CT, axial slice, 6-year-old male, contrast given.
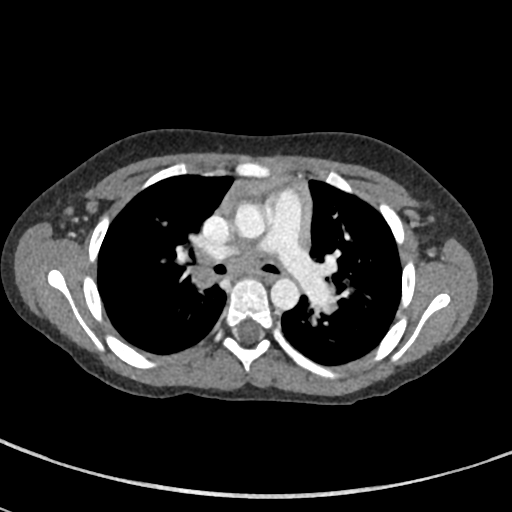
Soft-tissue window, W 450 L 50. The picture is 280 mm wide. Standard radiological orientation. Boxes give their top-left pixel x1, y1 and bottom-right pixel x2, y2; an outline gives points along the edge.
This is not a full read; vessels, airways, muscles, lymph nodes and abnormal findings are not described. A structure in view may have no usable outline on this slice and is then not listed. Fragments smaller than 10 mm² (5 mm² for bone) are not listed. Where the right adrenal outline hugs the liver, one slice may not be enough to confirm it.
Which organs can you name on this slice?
Right lung, thymus, vertebral canal, esophagus and left lung.
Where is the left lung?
Outline [313, 179, 355, 194, 376, 208, 391, 230, 402, 266, 400, 302, 389, 329, 371, 352, 339, 366, 321, 365, 303, 355, 287, 341, 280, 325, 281, 315, 301, 296, 307, 298, 317, 314, 329, 312, 337, 298, 331, 281, 337, 269, 335, 259, 329, 255, 322, 261, 316, 261, 309, 254, 311, 198, 308, 183].
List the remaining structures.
Right lung: outline [176, 176, 226, 176, 231, 180, 211, 213, 195, 231, 186, 232, 182, 243, 173, 247, 174, 256, 160, 255, 157, 259, 160, 264, 174, 264, 182, 268, 178, 284, 187, 279, 203, 297, 215, 286, 224, 293, 225, 302, 215, 322, 199, 340, 175, 351, 156, 353, 129, 341, 112, 322, 98, 288, 98, 258, 108, 229, 131, 201, 147, 188] with a hole [156, 216, 166, 219, 168, 227, 163, 228, 156, 222, 153, 219]
Thymus: outline [274, 176, 299, 178, 306, 183, 309, 189, 311, 199, 311, 218, 309, 239, 306, 246, 301, 245, 299, 242, 302, 223, 302, 202, 300, 194, 298, 190, 287, 181, 275, 185, 259, 197, 237, 198, 233, 202, 227, 215, 225, 215, 220, 209, 221, 202, 237, 180, 264, 180]
Vertebral canal: x1=238 y1=318 x2=259 y2=343
Esophagus: x1=251 y1=274 x2=272 y2=283
Bone: outline [54, 269, 57, 270, 63, 276, 66, 287, 77, 312, 84, 323, 97, 338, 102, 346, 102, 349, 100, 349, 95, 344, 78, 321, 72, 306, 66, 296, 59, 289, 52, 286, 48, 282, 48, 274]; x1=83 y1=277 x2=101 y2=320; outline [105, 218, 108, 221, 107, 228, 97, 253, 92, 261, 89, 257, 90, 240, 95, 228]; outline [109, 336, 119, 340, 141, 355, 147, 361, 152, 363, 153, 365, 146, 368, 140, 368, 124, 361, 108, 345, 106, 339]; outline [181, 164, 183, 164, 185, 167, 184, 173, 181, 172, 169, 175, 144, 186, 146, 182, 155, 174, 162, 170]; outline [226, 338, 231, 338, 244, 350, 254, 350, 262, 340, 267, 340, 269, 344, 262, 353, 249, 363, 249, 368, 247, 370, 244, 366, 244, 363, 224, 344]; x1=228 y1=280 x2=271 y2=327; x1=238 y1=164 x2=267 y2=176; outline [275, 330, 279, 332, 284, 341, 298, 354, 313, 364, 329, 371, 333, 374, 333, 376, 330, 377, 320, 375, 300, 365, 285, 350, 275, 337]; x1=326 y1=172 x2=351 y2=191; outline [402, 319, 405, 319, 405, 328, 399, 340, 385, 356, 380, 359, 376, 359, 375, 358, 377, 352, 383, 339, 390, 329]; outline [381, 205, 387, 206, 394, 212, 399, 219, 404, 234, 403, 240, 401, 242, 397, 241, 391, 227, 380, 210]; outline [442, 293, 446, 293, 449, 296, 450, 300, 447, 305, 434, 311, 425, 320, 415, 339, 405, 351, 397, 359, 394, 360, 393, 356, 405, 345, 412, 336, 421, 317, 432, 300]; x1=402 y1=263 x2=415 y2=306
Body surface (skin): outline [166, 128, 250, 135, 347, 132, 375, 138, 397, 148, 432, 175, 459, 202, 474, 223, 492, 274, 491, 298, 485, 314, 473, 331, 436, 367, 389, 393, 353, 403, 324, 405, 240, 401, 193, 395, 154, 398, 127, 393, 104, 383, 29, 325, 13, 308, 1, 291, 1, 243, 19, 216, 40, 194, 88, 158, 127, 136]